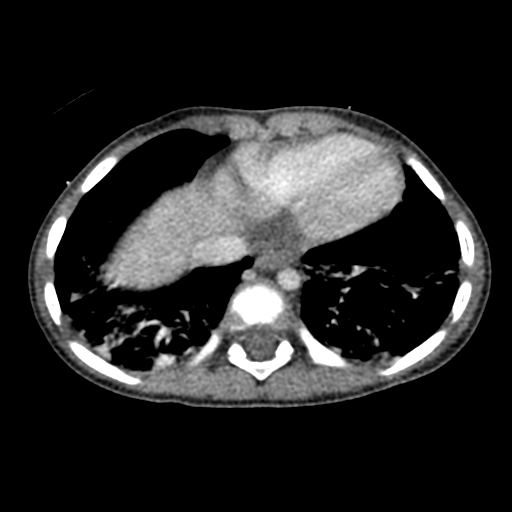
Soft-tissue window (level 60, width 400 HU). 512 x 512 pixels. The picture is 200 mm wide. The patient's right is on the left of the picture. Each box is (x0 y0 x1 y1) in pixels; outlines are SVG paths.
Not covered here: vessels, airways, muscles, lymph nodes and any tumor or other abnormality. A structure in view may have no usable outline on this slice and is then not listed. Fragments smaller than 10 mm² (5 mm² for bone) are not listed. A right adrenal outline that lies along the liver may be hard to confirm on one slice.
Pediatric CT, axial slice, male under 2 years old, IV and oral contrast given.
Anatomy:
- Right lung: outline M174 130L224 136L227 143L208 156L190 179L163 189L138 210L96 266H87L90 269L88 276L95 284L87 291L82 288L72 291L69 294L71 303L97 291L139 297L115 305L106 320L115 323L111 328L83 327L62 308L55 285L56 252L68 221L82 198L127 155Z; (120 338 152 367); outline M208 268H229L237 273L222 315L214 324L203 321L208 333L204 341L189 343L173 351L169 345L174 339L187 340L189 338L187 333L192 328L190 310L179 307L170 317H159L155 313L156 307L147 304L142 298L152 292L172 286L196 269Z
- Liver: outline M190 180L199 181L247 230L219 231L200 238L191 248L180 276L170 282L152 287H131L107 280L104 277L106 267L135 222L162 195Z
- Heart: outline M338 131L361 136L390 151L399 162L404 180L399 196L388 210L339 237L307 244L288 210L262 219L242 220L205 184L244 139H307Z
- Vertebral canal: outline M258 325L267 327L271 330L275 338V348L273 354L268 357L251 358L246 352L244 346V337L252 327Z
- Esophagus: (256 250 285 270)
- Left lung: outline M408 168L438 200L451 221L459 255L456 267L445 273L457 281L455 295L440 324L420 343L404 353H397L381 349L375 337L371 349L362 357L351 347L319 339L312 333L302 318L304 286L320 280L336 290L337 303L327 308L334 315L329 322L336 324L339 305L351 289V281L371 272L386 275L389 270L377 263H312L309 257L347 242L388 219L403 201Z with a hole M413 274L430 276L425 290L415 299L400 285Z
- Bone: (44 282 60 323); (46 216 65 257); outline M72 342H75L83 346L94 355L101 358L125 374L138 379L139 381L134 384H129L94 369L76 355L70 346Z; (81 157 115 191); outline M213 335H216L218 339L214 348L197 362H195L196 357L210 341Z; outline M284 340L288 342L292 348V352L289 356V359L262 379L257 378L253 374L236 365L229 359V349L233 344H237L245 353V357L247 360L251 362L270 361L276 356V350Z; outline M257 285L265 286L277 293L282 302V309L270 322L247 324L241 316L232 309L233 301L236 296L246 288H251Z; outline M302 329H305L311 337L322 346L336 354L344 364L341 366H336L316 362L311 356L310 351L302 338Z; outline M440 331H443L445 333L443 338L428 354L407 367L394 373H382L383 371L390 368L398 359L402 358Z; outline M411 158L419 162L436 181L443 193V199L438 197L425 184L409 162Z; (452 282 471 320); (456 221 474 265)
- Body surface (skin): outline M298 105L348 108L396 128L434 164L473 215L487 245L491 278L479 322L458 352L421 377L375 393L329 404L277 408H209L140 400L100 387L67 365L52 348L36 319L29 293L28 269L32 248L45 218L75 178L122 136L174 112L208 106L256 109Z